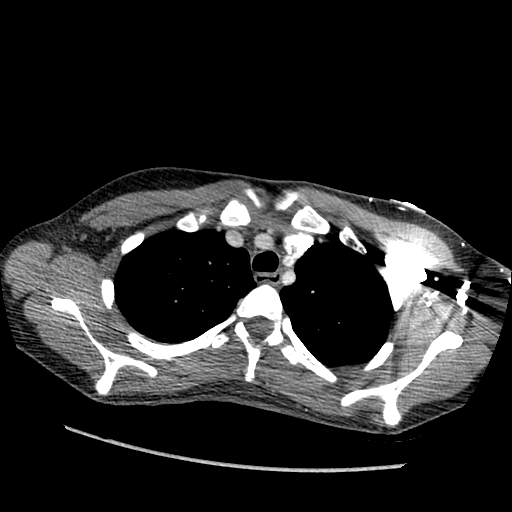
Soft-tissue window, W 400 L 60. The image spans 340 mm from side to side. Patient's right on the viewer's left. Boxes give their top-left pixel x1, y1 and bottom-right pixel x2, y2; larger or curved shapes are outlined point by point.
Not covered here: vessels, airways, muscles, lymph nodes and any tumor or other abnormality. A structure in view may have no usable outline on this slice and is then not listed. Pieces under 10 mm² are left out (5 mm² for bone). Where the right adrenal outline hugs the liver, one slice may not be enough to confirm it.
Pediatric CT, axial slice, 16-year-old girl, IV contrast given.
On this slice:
Right lung: outline [172, 229, 188, 233, 203, 229, 222, 232, 230, 246, 247, 251, 255, 285, 237, 301, 224, 320, 191, 339, 165, 342, 141, 333, 129, 323, 116, 302, 114, 278, 128, 253, 148, 238]
Spinal canal: x1=246 y1=316 x2=273 y2=338
Esophagus: x1=253 y1=271 x2=281 y2=285
Left lung: outline [338, 242, 370, 262, 387, 289, 391, 315, 383, 342, 368, 359, 332, 364, 321, 361, 298, 336, 280, 293, 297, 279, 296, 263, 309, 248]
Bones: outline [53, 297, 70, 299, 73, 301, 78, 307, 83, 322, 90, 335, 106, 349, 115, 354, 139, 360, 153, 367, 156, 371, 156, 374, 151, 376, 146, 371, 137, 366, 127, 364, 122, 365, 117, 369, 107, 392, 104, 394, 100, 393, 96, 388, 96, 384, 106, 369, 104, 358, 73, 314, 67, 311, 55, 310, 51, 306]; x1=101 y1=279 x2=113 y2=308; outline [138, 233, 143, 234, 143, 239, 141, 242, 132, 249, 123, 253, 121, 250, 122, 244, 128, 238]; outline [232, 316, 235, 318, 218, 332, 219, 334, 224, 334, 227, 337, 227, 340, 220, 346, 215, 348, 210, 344, 206, 347, 201, 347, 186, 354, 173, 356, 170, 359, 154, 358, 135, 348, 128, 338, 131, 333, 135, 333, 152, 343, 160, 345, 181, 344, 197, 338]; x1=177 y1=214 x2=198 y2=231; x1=199 y1=215 x2=205 y2=222; x1=220 y1=200 x2=250 y2=226; outline [239, 322, 243, 324, 248, 333, 246, 337, 248, 342, 252, 347, 257, 348, 259, 350, 259, 355, 253, 370, 253, 377, 249, 381, 246, 379, 247, 367, 249, 363, 249, 353, 246, 346, 235, 331, 235, 327]; outline [263, 285, 270, 286, 277, 293, 281, 304, 280, 321, 288, 318, 295, 335, 305, 348, 335, 376, 334, 381, 329, 381, 319, 376, 299, 362, 295, 364, 290, 362, 282, 353, 282, 348, 293, 344, 281, 327, 282, 340, 279, 343, 270, 345, 265, 341, 274, 329, 274, 319, 270, 319, 264, 315, 245, 317, 238, 314, 237, 310, 242, 301, 253, 290]; x1=247 y1=190 x2=259 y2=205; x1=278 y1=193 x2=297 y2=209; x1=291 y1=206 x2=329 y2=233; outline [345, 227, 351, 230, 358, 241, 363, 246, 363, 250, 358, 251, 353, 249, 347, 245, 344, 240, 342, 241, 340, 239, 340, 233]; outline [446, 331, 451, 331, 459, 335, 462, 339, 461, 344, 452, 350, 447, 349, 439, 352, 423, 371, 400, 391, 396, 398, 396, 408, 400, 415, 397, 423, 392, 425, 386, 423, 383, 417, 385, 401, 378, 395, 369, 395, 348, 405, 342, 405, 342, 398, 351, 392, 379, 387, 394, 382, 413, 371, 422, 361, 422, 358, 432, 341]; outline [387, 342, 392, 344, 392, 350, 385, 360, 377, 367, 369, 370, 365, 369, 382, 346]; x1=388 y1=274 x2=403 y2=308
Skin surface: outline [154, 167, 190, 168, 271, 180, 300, 180, 355, 194, 406, 202, 445, 224, 480, 252, 505, 266, 510, 270, 510, 295, 491, 355, 468, 397, 453, 411, 406, 433, 370, 435, 221, 401, 194, 401, 179, 405, 106, 405, 85, 397, 47, 371, 26, 355, 14, 338, 1, 296, 1, 248, 26, 228, 60, 214, 104, 184, 130, 172]